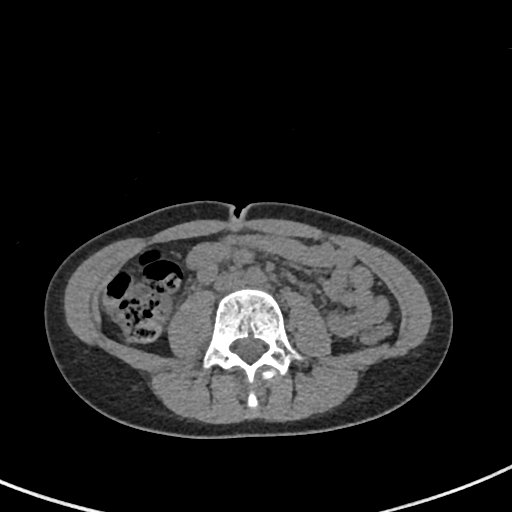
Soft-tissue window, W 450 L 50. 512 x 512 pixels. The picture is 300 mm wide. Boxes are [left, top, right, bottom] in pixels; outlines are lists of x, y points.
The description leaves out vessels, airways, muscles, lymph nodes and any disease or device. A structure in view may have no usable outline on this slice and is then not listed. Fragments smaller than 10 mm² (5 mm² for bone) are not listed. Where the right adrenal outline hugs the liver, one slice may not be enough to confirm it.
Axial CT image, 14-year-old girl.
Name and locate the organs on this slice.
- Small bowel: outline 255,234 291,238 308,246 329,241 337,250 347,250 356,259 354,267 363,265 371,272 371,293 375,297 384,295 390,312 355,333 341,337 328,328 327,316 332,310 353,313 355,308 331,300 322,290 320,278 329,278 335,269 332,266 304,265 274,253 257,251 253,262 248,264 237,265 228,258 223,260 217,266 215,279 203,285 197,280 196,271 185,265 186,254 196,244 217,242 225,235
- Large bowel: outline 151,246 181,266 181,288 172,295 173,311 160,334 150,343 133,344 126,341 121,329 102,311 100,298 108,281 121,268 132,274 138,272 135,257 141,250; [358, 321, 393, 345]
- Bone: outline 246,289 261,291 271,296 279,308 287,341 296,353 283,374 269,364 262,364 256,368 250,381 246,371 239,365 224,368 218,363 213,363 205,367 204,358 212,341 220,302 230,294 with a hole 250,333 269,344 268,350 250,366 228,349 237,337 245,337; [248, 393, 257, 406]; [263, 371, 274, 378]
- Body surface (skin): outline 202,200 237,207 259,202 282,202 321,210 373,230 415,254 442,283 452,312 449,346 430,380 404,404 380,417 349,427 300,435 221,439 177,437 130,427 90,406 68,384 48,344 44,306 52,277 71,253 95,236 154,210